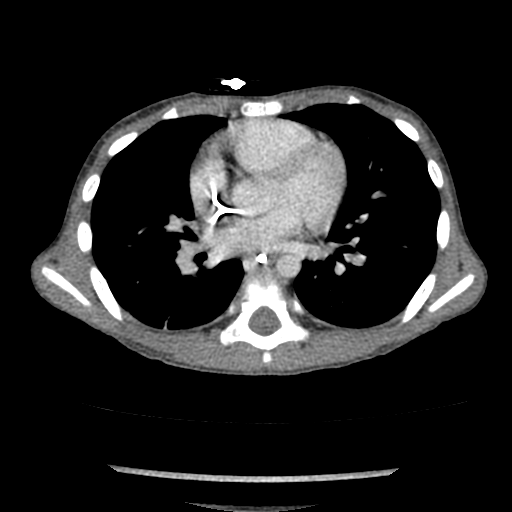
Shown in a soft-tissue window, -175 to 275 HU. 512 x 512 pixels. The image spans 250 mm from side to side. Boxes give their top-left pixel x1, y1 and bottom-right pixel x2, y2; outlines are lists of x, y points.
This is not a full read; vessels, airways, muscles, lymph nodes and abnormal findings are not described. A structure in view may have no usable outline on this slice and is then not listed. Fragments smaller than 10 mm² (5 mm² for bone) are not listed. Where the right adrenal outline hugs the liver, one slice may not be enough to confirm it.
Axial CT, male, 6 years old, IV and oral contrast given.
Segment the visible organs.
Spinal canal: outline [262, 306, 272, 310, 277, 316, 280, 324, 272, 333, 266, 336, 262, 336, 256, 333, 250, 327, 249, 324, 251, 315]
Right lung: outline [188, 116, 215, 116, 225, 122, 202, 140, 189, 164, 187, 186, 193, 217, 186, 219, 173, 212, 167, 215, 163, 226, 166, 233, 183, 234, 190, 230, 194, 236, 177, 239, 179, 247, 173, 261, 182, 276, 198, 279, 201, 267, 195, 257, 203, 253, 205, 258, 201, 266, 204, 269, 211, 270, 222, 262, 238, 260, 243, 275, 229, 303, 218, 315, 198, 325, 172, 329, 168, 326, 169, 316, 160, 327, 155, 327, 133, 315, 114, 296, 92, 252, 92, 205, 104, 170, 119, 152, 159, 122]
Left lung: outline [318, 104, 360, 104, 390, 121, 418, 148, 439, 196, 435, 258, 429, 272, 401, 310, 374, 325, 348, 327, 322, 319, 306, 308, 294, 287, 305, 261, 323, 262, 342, 247, 349, 249, 341, 254, 341, 260, 335, 261, 333, 272, 337, 276, 347, 270, 347, 265, 360, 267, 367, 261, 367, 256, 357, 248, 358, 235, 344, 242, 333, 241, 328, 236, 348, 194, 348, 167, 344, 153, 325, 131, 288, 117, 292, 112] with a hole [376, 189, 383, 189, 388, 196, 372, 200, 369, 196] with a hole [365, 211, 370, 216, 363, 224, 349, 230, 344, 228, 348, 221]
Heart: outline [248, 117, 306, 124, 328, 135, 341, 151, 346, 179, 339, 209, 327, 232, 307, 249, 231, 251, 212, 243, 200, 230, 188, 185, 193, 158, 200, 145, 220, 127]
Esophagus: x1=255 y1=250 x2=270 y2=266
Skeleton: outline [44, 267, 53, 270, 63, 277, 88, 301, 89, 304, 83, 304, 71, 293, 49, 279, 42, 272, 42, 269]; x1=77 y1=222 x2=91 y2=251; x1=82 y1=175 x2=99 y2=200; outline [94, 268, 101, 274, 105, 280, 117, 304, 120, 314, 119, 319, 114, 317, 105, 307, 93, 286, 90, 273]; x1=108 y1=132 x2=136 y2=154; x1=164 y1=109 x2=175 y2=118; outline [251, 283, 256, 283, 264, 289, 271, 285, 276, 286, 279, 297, 285, 302, 289, 318, 296, 326, 303, 329, 307, 335, 302, 339, 279, 343, 269, 349, 259, 348, 240, 340, 224, 344, 220, 339, 220, 335, 241, 313, 242, 303, 248, 300, 247, 287] with a hole [261, 305, 271, 308, 282, 324, 277, 331, 268, 336, 256, 334, 247, 325, 252, 313]; outline [273, 101, 276, 101, 281, 106, 280, 110, 275, 113, 258, 116, 248, 116, 242, 110, 244, 104, 248, 102, 265, 104, 267, 102]; x1=264 y1=354 x2=271 y2=363; x1=295 y1=304 x2=301 y2=311; x1=349 y1=97 x2=358 y2=103; x1=395 y1=119 x2=418 y2=140; outline [430, 275, 434, 277, 434, 284, 432, 290, 414, 315, 407, 321, 404, 321, 403, 319, 410, 301, 422, 283]; x1=428 y1=160 x2=443 y2=186; outline [469, 274, 473, 276, 473, 279, 464, 290, 435, 310, 431, 311, 429, 309, 430, 306, 440, 297]; x1=437 y1=211 x2=449 y2=247
Outer skin contour: outline [318, 86, 347, 86, 376, 94, 408, 108, 425, 123, 443, 155, 467, 236, 485, 270, 485, 287, 470, 309, 396, 349, 349, 365, 295, 375, 226, 375, 185, 369, 141, 355, 61, 311, 38, 292, 32, 279, 34, 262, 58, 231, 88, 155, 102, 135, 117, 122, 151, 104, 184, 94, 210, 92, 248, 97]